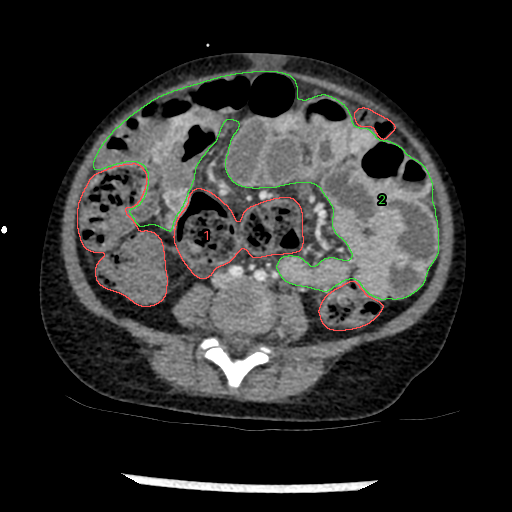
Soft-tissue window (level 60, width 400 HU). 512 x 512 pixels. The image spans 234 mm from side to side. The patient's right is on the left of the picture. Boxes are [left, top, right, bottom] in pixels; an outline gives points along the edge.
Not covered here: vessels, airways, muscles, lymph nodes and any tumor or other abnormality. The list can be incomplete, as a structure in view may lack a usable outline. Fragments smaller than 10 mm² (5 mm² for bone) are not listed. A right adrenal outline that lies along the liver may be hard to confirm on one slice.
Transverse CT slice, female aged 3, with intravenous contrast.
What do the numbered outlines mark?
1: large bowel
2: small bowel
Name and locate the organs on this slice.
Small bowel: outline 252,71 277,71 290,75 295,80 299,99 321,94 335,98 347,108 355,126 367,128 380,140 398,145 425,167 432,182 438,253 423,284 416,291 403,298 380,299 369,294 353,278 327,291 285,281 276,268 283,256 298,256 314,266 324,258 348,260 352,254 335,233 332,206 315,184 296,182 252,188 231,180 225,169 225,159 230,140 239,125 235,120 227,119 223,123 216,141 197,164 191,187 170,231 154,224 139,226 129,212 140,203 146,192 148,173 142,164 126,161 94,169 94,158 106,138 151,100 206,80
Large bowel: outline 132,163 143,168 147,179 140,200 127,207 126,213 139,230 158,235 164,251 166,293 161,301 150,306 138,305 98,283 95,267 104,254 86,249 77,228 78,202 89,179 108,168; outline 196,188 218,197 237,221 250,206 273,198 293,198 302,212 301,249 252,257 242,248 208,277 197,277 182,260 173,237 176,221 190,193; [318, 281, 383, 330]; outline 362,107 368,108 390,120 395,126 394,130 386,138 382,139 377,135 372,127 358,125 354,118 354,112 358,108
Bone: outline 212,338 217,341 218,344 216,346 220,347 230,361 233,363 239,360 242,361 258,351 261,352 261,348 266,348 269,350 268,352 264,353 268,357 268,360 253,366 241,379 236,387 232,386 229,384 228,378 221,367 205,356 205,353 209,348 203,348 201,345 205,340
Body surface (skin): outline 225,53 313,58 362,78 390,98 420,128 454,184 466,237 465,273 457,311 434,360 392,404 374,415 337,422 282,423 201,417 131,405 101,395 80,381 61,360 47,335 40,310 44,237 56,193 75,155 103,119 147,82 180,64